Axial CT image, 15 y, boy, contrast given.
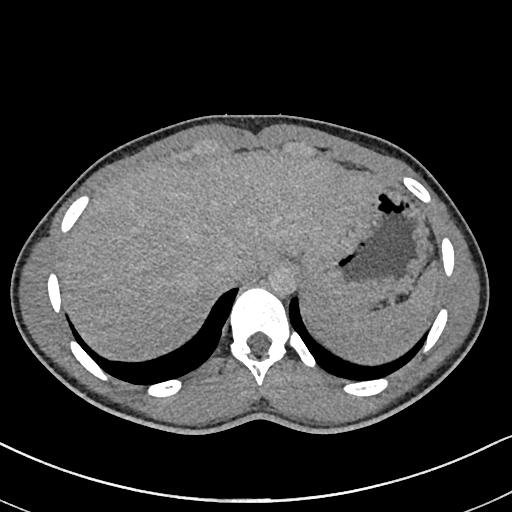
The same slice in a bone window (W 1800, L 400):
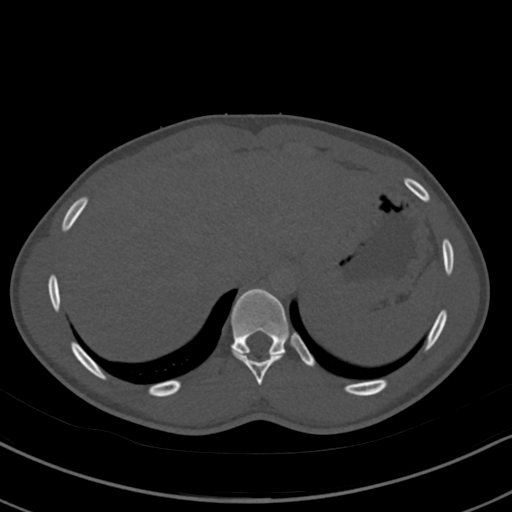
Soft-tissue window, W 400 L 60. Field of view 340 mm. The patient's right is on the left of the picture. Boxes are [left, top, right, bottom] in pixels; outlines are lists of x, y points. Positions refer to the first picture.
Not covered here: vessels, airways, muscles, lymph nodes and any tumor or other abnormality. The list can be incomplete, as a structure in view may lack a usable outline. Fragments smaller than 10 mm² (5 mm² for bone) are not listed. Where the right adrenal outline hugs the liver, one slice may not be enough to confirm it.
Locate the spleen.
Outline 435,260 438,277 431,316 421,336 403,354 379,364 356,363 334,354 308,331 300,312 300,297 304,292 338,308 376,312 408,300.
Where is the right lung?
Outline 227,292 231,294 231,307 221,327 215,348 203,362 177,377 156,383 126,381 102,368 79,341 81,339 91,351 111,362 134,363 154,360 189,342 200,331 219,298.
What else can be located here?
Spinal canal: outline 256,334 263,334 269,340 268,348 264,353 260,355 253,352 250,347 250,340 252,336
Left lung: outline 292,301 297,303 301,322 313,341 344,362 356,366 374,368 394,362 407,354 415,346 418,347 410,359 386,375 372,379 352,379 336,375 326,370 316,360 300,334 294,328 290,320 290,305
Liver: outline 263,150 339,164 349,171 381,177 392,185 379,185 355,219 329,245 298,258 280,259 224,290 199,328 177,347 149,359 133,361 107,358 91,347 68,316 60,275 68,238 90,202 109,186 158,164
Stomach: outline 381,187 407,196 421,218 426,235 422,266 411,285 400,294 380,299 364,310 338,305 309,287 303,275 303,263 335,244
Skeleton: outline 51,274 53,274 56,277 58,282 60,294 60,305 58,311 56,311 53,308 48,293 47,283; outline 83,196 87,197 88,199 86,206 72,226 68,230 63,231 61,228 61,224 65,213 77,199; outline 71,342 75,342 90,357 104,374 106,379 104,380 94,375 80,363 71,350; outline 169,380 177,380 180,383 180,387 175,393 169,396 158,397 151,395 148,392 151,386; outline 252,288 264,289 279,300 285,312 289,335 295,332 299,336 314,360 312,366 302,361 288,336 283,345 285,352 267,369 261,384 258,384 249,368 232,353 231,345 234,341 232,310 237,299 with a hole 258,330 268,335 272,341 268,350 269,357 260,362 249,359 246,355 250,351 246,339; outline 379,379 384,379 387,382 387,384 381,391 376,394 369,396 357,396 348,393 344,389 348,384 351,383; outline 407,177 414,179 425,188 430,197 428,201 425,202 421,200 408,189 403,181 404,178; outline 443,309 447,313 445,325 434,344 425,351 424,348 427,342 428,334 437,315; outline 445,238 449,240 454,252 453,268 452,272 449,275 445,272 443,266 441,248 442,241
Outer skin contour: outline 216,114 299,116 377,136 415,158 456,206 483,257 489,302 479,334 470,349 446,377 419,399 380,421 339,433 310,433 258,419 213,433 187,435 142,425 91,404 53,375 28,347 14,320 10,284 18,255 45,214 86,169 115,148 160,128